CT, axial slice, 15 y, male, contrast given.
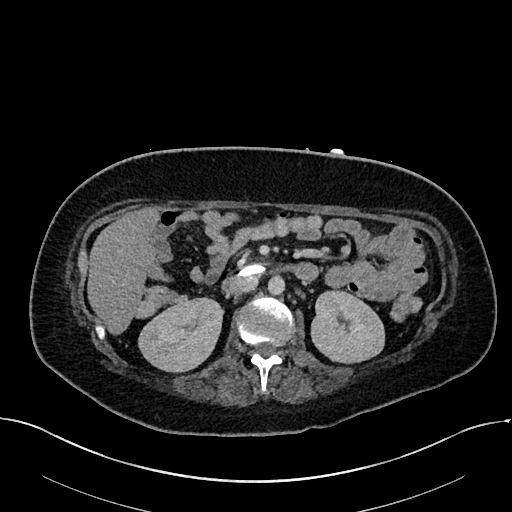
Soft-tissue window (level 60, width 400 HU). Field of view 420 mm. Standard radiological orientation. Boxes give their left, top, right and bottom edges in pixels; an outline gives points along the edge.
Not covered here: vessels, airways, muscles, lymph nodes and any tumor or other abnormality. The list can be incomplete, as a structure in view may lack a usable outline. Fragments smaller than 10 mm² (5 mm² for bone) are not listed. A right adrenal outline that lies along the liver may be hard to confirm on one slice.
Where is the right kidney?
Outline (194, 298) (210, 298) (221, 306) (223, 316) (217, 342) (210, 354) (193, 369) (182, 372) (159, 369) (142, 354) (138, 336) (162, 311).
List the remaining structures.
- Liver: outline (147, 210) (157, 210) (159, 217) (149, 241) (143, 288) (129, 323) (123, 331) (114, 335) (88, 300) (90, 252) (98, 234) (111, 224)
- Large intestine: outline (149, 284) (158, 284) (178, 290) (185, 293) (187, 295) (187, 298) (184, 301) (173, 303) (164, 307) (149, 318) (138, 319) (134, 315) (142, 298) (144, 288); outline (279, 211) (285, 211) (288, 216) (276, 217) (270, 221) (263, 220) (263, 217) (265, 215); outline (400, 293) (408, 293) (417, 296) (421, 299) (422, 303) (420, 309) (416, 314) (409, 315) (402, 322) (397, 322) (389, 316) (389, 313) (395, 298)
- Small intestine: outline (163, 210) (192, 210) (199, 214) (217, 210) (221, 215) (227, 211) (237, 212) (241, 219) (221, 230) (230, 240) (237, 229) (270, 223) (276, 219) (316, 215) (323, 219) (323, 224) (319, 229) (321, 236) (318, 239) (298, 239) (296, 233) (291, 231) (286, 236) (248, 241) (227, 259) (217, 281) (209, 286) (195, 283) (189, 276) (195, 266) (204, 274) (209, 268) (210, 257) (206, 249) (213, 241) (204, 233) (206, 225) (202, 220) (179, 222) (177, 228) (167, 237) (173, 258) (160, 265) (174, 278) (174, 282) (170, 283) (147, 275) (150, 243); outline (301, 261) (310, 262) (317, 267) (318, 274) (315, 279) (311, 281) (305, 281) (296, 276) (295, 272) (298, 268) (298, 263); outline (331, 219) (358, 221) (362, 228) (374, 235) (385, 235) (398, 224) (410, 226) (424, 244) (423, 265) (427, 270) (427, 281) (414, 292) (402, 290) (392, 300) (381, 302) (358, 296) (347, 285) (328, 286) (324, 277) (329, 268) (334, 265) (349, 266) (358, 254) (356, 239) (350, 232) (327, 234) (323, 231) with a hole (368, 253) (386, 256) (390, 260) (389, 265) (384, 270) (375, 270) (365, 259)
- Duodenum: outline (260, 262) (292, 263) (297, 265) (297, 267) (292, 272) (282, 272) (273, 275) (237, 277) (232, 279) (225, 289) (222, 289) (222, 283) (227, 274) (246, 264)
- Spinal canal: outline (261, 342) (269, 343) (274, 347) (275, 350) (270, 356) (262, 356) (257, 351) (256, 346)
- Left kidney: outline (332, 289) (355, 296) (378, 315) (384, 331) (384, 346) (377, 355) (356, 363) (339, 363) (332, 361) (317, 349) (311, 338) (311, 324) (316, 315) (315, 302) (320, 294)
- Bones: left=97, top=327, right=103, bottom=337; outline (240, 326) (242, 326) (242, 328) (245, 331) (251, 334) (263, 336) (269, 339) (266, 341) (259, 341) (255, 343) (247, 342) (242, 338); outline (256, 353) (265, 360) (274, 354) (281, 359) (280, 363) (273, 364) (267, 371) (267, 379) (264, 390) (262, 389) (261, 385) (262, 383) (260, 377) (260, 370) (251, 361) (252, 356); outline (259, 298) (273, 298) (283, 304) (291, 314) (291, 323) (287, 317) (278, 318) (272, 313) (270, 313) (269, 310) (266, 311) (263, 308) (261, 309) (258, 306) (254, 305) (253, 302)
- Skin surface: outline (203, 146) (294, 148) (386, 162) (410, 170) (442, 188) (471, 219) (493, 277) (497, 320) (483, 358) (466, 373) (442, 385) (333, 425) (258, 437) (175, 435) (156, 431) (109, 411) (65, 381) (37, 353) (28, 312) (34, 268) (54, 215) (75, 188) (111, 164) (147, 152)